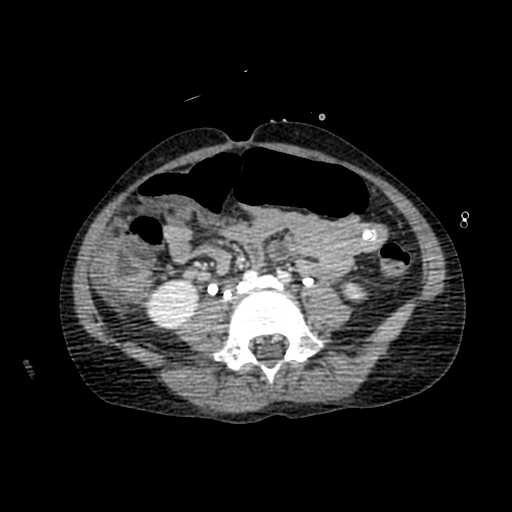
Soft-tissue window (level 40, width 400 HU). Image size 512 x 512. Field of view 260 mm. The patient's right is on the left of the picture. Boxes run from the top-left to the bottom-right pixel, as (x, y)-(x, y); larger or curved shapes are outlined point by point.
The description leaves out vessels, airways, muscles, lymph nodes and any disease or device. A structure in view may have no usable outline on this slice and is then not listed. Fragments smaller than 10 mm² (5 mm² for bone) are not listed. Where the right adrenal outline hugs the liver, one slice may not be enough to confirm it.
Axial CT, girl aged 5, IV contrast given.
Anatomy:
[{"structure": "large bowel", "location": ["outline (256, 144) (350, 166) (369, 185) (371, 199) (367, 211) (358, 216) (332, 219) (293, 209) (232, 202) (216, 218) (172, 215) (166, 220) (164, 242) (144, 295) (125, 308) (107, 304) (90, 279) (88, 264) (104, 229) (130, 191) (155, 172) (221, 150)", "(378, 240)-(412, 278)"], "area": "area 50.4 cm²"},
{"structure": "right kidney", "location": ["(147, 280)-(198, 327)"], "area": "area 4.9 cm²"},
{"structure": "small bowel", "location": ["outline (173, 220) (191, 227) (192, 245) (194, 248) (203, 242) (211, 241) (226, 249) (232, 257) (228, 271) (224, 274) (219, 273) (216, 270) (215, 261) (207, 255) (197, 255) (189, 262) (182, 264) (173, 261) (170, 257) (168, 243) (168, 226)", "outline (247, 207) (336, 222) (366, 220) (384, 224) (387, 232) (374, 248) (359, 254) (346, 273) (336, 279) (298, 273) (285, 267) (261, 271) (243, 245) (221, 232) (225, 225) (244, 219)"], "area": "area 23.9 cm²"},
{"structure": "left kidney", "location": ["(346, 282)-(367, 298)"]},
{"structure": "bone", "location": ["outline (259, 292) (286, 294) (285, 297) (302, 315) (309, 332) (321, 341) (319, 350) (303, 361) (286, 360) (289, 340) (282, 333) (268, 333) (254, 336) (248, 342) (248, 349) (256, 363) (244, 363) (238, 369) (233, 369) (224, 361) (216, 359) (214, 354) (227, 344) (235, 311) (245, 298)", "(262, 364)-(279, 380)"]},
{"structure": "body surface (skin)", "location": ["outline (282, 120) (319, 126) (352, 144) (414, 192) (443, 225) (457, 253) (465, 290) (463, 334) (449, 368) (420, 393) (386, 405) (343, 409) (308, 417) (271, 417) (251, 423) (161, 415) (121, 407) (100, 398) (78, 372) (60, 322) (62, 271) (82, 223) (110, 187) (141, 156) (163, 140) (186, 130) (211, 128) (241, 141) (261, 126)"]}]